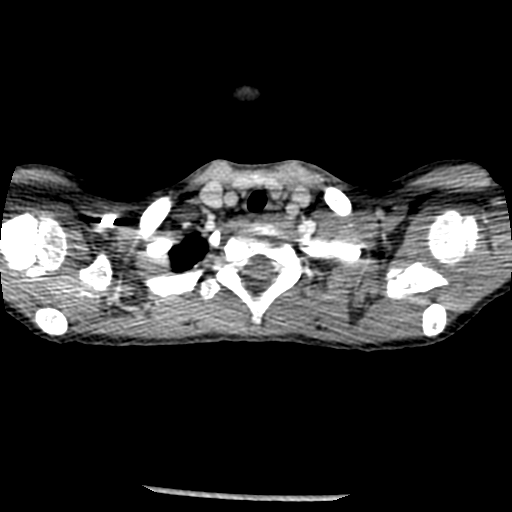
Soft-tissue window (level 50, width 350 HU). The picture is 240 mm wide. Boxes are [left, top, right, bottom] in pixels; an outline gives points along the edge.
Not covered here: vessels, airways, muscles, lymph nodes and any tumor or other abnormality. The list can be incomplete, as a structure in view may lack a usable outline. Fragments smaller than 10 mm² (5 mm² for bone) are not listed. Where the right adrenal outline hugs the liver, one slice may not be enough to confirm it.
Axial CT image, 6-year-old male, with intravenous and oral contrast.
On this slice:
| Label | Position |
|---|---|
| Right lung | [170, 234, 206, 270] |
| Spinal canal | [240, 257, 278, 288] |
| Esophagus | [256, 207, 282, 222] |
| Bones | outline 24,214 32,216 38,225 42,218 49,218 56,222 64,233 65,253 57,268 46,269 40,275 31,276 26,274 26,268 19,270 8,265 9,262 1,251 2,227 7,221; [35, 308, 67, 334]; [79, 255, 111, 289]; [140, 198, 170, 234]; [146, 239, 172, 257]; [147, 271, 201, 296]; [201, 279, 219, 298]; [209, 230, 219, 245]; outline 231,238 263,243 272,249 281,248 288,244 299,259 301,272 298,279 292,286 273,299 258,317 258,322 253,319 254,314 248,305 216,278 220,268 232,263 227,260 224,250 with a hole 256,253 262,253 271,258 275,266 274,269 279,274 259,297 252,298 244,289 236,272 248,262 249,257; [302, 241, 360, 262]; [324, 187, 350, 215]; [387, 262, 447, 297]; [422, 304, 445, 335]; [428, 211, 478, 262] |
| Skin surface | outline 447,159 466,160 482,167 495,180 510,208 510,290 488,304 455,333 429,345 356,351 281,342 224,341 155,346 60,343 33,333 1,301 1,208 14,176 30,164 61,168 116,194 136,195 171,184 201,166 219,160 254,164 297,160 353,183 375,185 425,164 |